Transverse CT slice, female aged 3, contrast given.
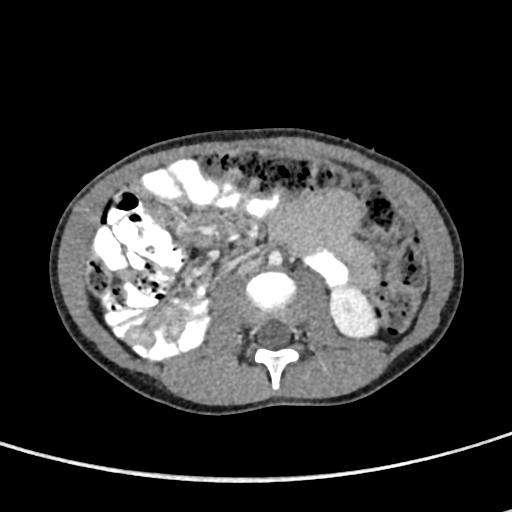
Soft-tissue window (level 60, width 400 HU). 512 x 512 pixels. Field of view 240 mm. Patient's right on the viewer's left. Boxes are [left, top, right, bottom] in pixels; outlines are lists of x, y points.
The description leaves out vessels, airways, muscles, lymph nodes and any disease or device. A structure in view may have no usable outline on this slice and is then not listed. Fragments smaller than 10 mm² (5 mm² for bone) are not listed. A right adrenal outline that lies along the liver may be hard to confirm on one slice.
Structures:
Large intestine: outline 136,178 153,200 185,220 189,212 214,213 214,222 194,226 198,234 212,235 214,242 210,247 195,247 190,251 170,290 156,305 107,311 86,286 86,255 91,244 108,270 128,282 136,278 136,271 130,266 112,228 98,222 111,193 119,185; outline 249,146 304,152 361,172 371,182 392,191 408,206 425,242 429,274 419,307 404,332 395,336 387,334 365,293 380,286 383,274 376,249 353,235 367,212 365,202 358,195 330,185 301,195 282,184 263,194 233,180 204,174 193,157
Small intestine: outline 105,227 111,229 112,235 123,251 128,266 134,271 133,279 122,278 115,271 109,269 103,257 94,247 94,235 100,228; outline 210,266 212,270 208,295 212,304 211,323 205,340 195,349 171,359 150,361 121,340 104,319 104,314 108,313 154,308 177,294; outline 181,158 194,160 203,176 227,180 261,195 281,186 301,197 312,196 326,188 337,188 359,198 364,214 351,231 351,236 375,250 380,267 379,284 367,289 351,284 328,288 326,282 297,257 279,247 271,247 266,227 248,217 236,222 241,232 239,239 218,244 218,217 214,211 191,209 186,212 187,217 182,217 167,203 152,197 141,181 149,170
Left kidney: [330, 286, 376, 337]
Skeleton: [246, 272, 295, 309]; outline 259,349 266,349 271,351 292,349 298,354 296,360 288,362 283,367 279,376 279,386 276,389 272,387 272,376 267,366 264,363 257,362 255,360 255,354
Outer skin contour: outline 268,127 301,128 338,136 388,156 422,178 441,199 459,236 463,256 459,302 441,338 418,362 383,387 355,401 330,406 271,407 232,415 203,415 175,409 120,382 86,355 73,340 60,318 50,285 49,257 54,233 65,209 88,182 141,148 198,132